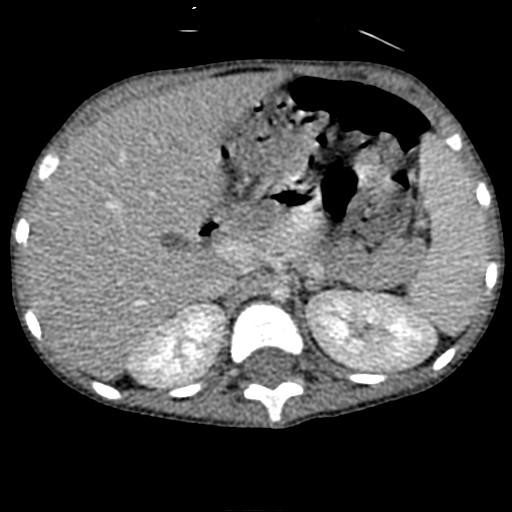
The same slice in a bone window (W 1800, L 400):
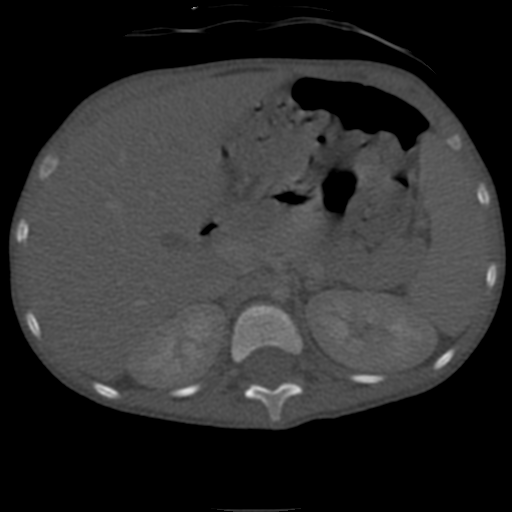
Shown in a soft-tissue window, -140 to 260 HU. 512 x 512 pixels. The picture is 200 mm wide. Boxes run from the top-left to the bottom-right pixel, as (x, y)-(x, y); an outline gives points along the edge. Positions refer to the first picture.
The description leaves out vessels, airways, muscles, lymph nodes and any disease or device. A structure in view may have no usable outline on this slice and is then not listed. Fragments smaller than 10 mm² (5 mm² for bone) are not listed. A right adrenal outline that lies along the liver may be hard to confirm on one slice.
Axial CT image, female aged 3, IV and oral contrast given.
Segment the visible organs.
Liver: outline (276, 72) (284, 74) (254, 94) (225, 130) (219, 146) (223, 189) (215, 205) (201, 216) (197, 224) (197, 238) (201, 245) (215, 255) (231, 274) (226, 292) (217, 299) (181, 305) (143, 328) (126, 345) (121, 372) (112, 380) (96, 378) (70, 364) (57, 351) (38, 321) (25, 283) (25, 261) (36, 202) (69, 147) (106, 115) (143, 96) (215, 78)
Right kidney: outline (202, 302) (215, 304) (225, 316) (223, 340) (208, 369) (186, 384) (169, 388) (145, 385) (131, 377) (126, 369) (125, 358) (133, 343) (152, 326) (170, 319) (188, 306)
Duodenum: (199, 203)-(251, 241)
Large intestine: outline (265, 94) (277, 95) (297, 113) (318, 121) (321, 146) (316, 159) (305, 169) (249, 176) (234, 170) (227, 163) (224, 145) (232, 123) (249, 104); outline (372, 144) (385, 145) (403, 155) (411, 164) (414, 178) (413, 218) (397, 237) (383, 243) (367, 241) (354, 227) (364, 188) (361, 152)
Spinal canal: (247, 353)-(291, 384)
Stomach: outline (277, 174) (304, 176) (312, 182) (319, 194) (319, 248) (316, 256) (309, 260) (293, 259) (278, 252) (263, 236) (252, 212) (251, 201) (255, 188) (264, 179)
Small intestine: outline (314, 72) (355, 76) (387, 86) (415, 103) (433, 122) (433, 128) (421, 135) (416, 147) (407, 155) (384, 139) (367, 140) (359, 146) (357, 199) (347, 222) (340, 227) (327, 217) (322, 194) (314, 178) (326, 128) (317, 115) (306, 115) (296, 109) (285, 90) (285, 82) (290, 76)
Left kidney: outline (331, 290) (376, 291) (409, 303) (434, 328) (437, 334) (435, 347) (419, 363) (388, 371) (363, 371) (331, 359) (312, 336) (305, 315) (306, 304) (312, 296)
Pancreas: outline (339, 235) (356, 238) (367, 252) (397, 240) (411, 240) (422, 245) (423, 254) (413, 271) (397, 285) (383, 289) (357, 287) (343, 282) (329, 270) (326, 264) (325, 247) (332, 238)
Spleen: outline (428, 134) (444, 142) (461, 160) (471, 180) (484, 227) (485, 265) (479, 295) (466, 327) (454, 335) (440, 331) (406, 294) (407, 285) (432, 242) (432, 227) (419, 190) (420, 147)
Bones: (15, 219)-(28, 244); (25, 311)-(40, 338); (39, 155)-(58, 179); (93, 382)-(119, 398); (172, 384)-(199, 396); outline (257, 304) (278, 307) (288, 315) (296, 326) (296, 331) (301, 339) (302, 346) (298, 353) (286, 351) (273, 345) (263, 345) (251, 351) (240, 361) (234, 360) (231, 350) (236, 322) (242, 312); outline (287, 382) (299, 385) (302, 389) (302, 392) (296, 395) (291, 395) (283, 402) (280, 408) (279, 419) (276, 420) (271, 419) (269, 409) (261, 400) (249, 398) (244, 395) (244, 391) (252, 384) (258, 384) (270, 390) (274, 390) (282, 383); (351, 374)-(383, 384); (434, 349)-(454, 369); (446, 134)-(461, 149); (475, 183)-(490, 206); (485, 263)-(497, 287)
Skin surface: outline (244, 58) (373, 62) (397, 68) (426, 86) (467, 133) (495, 191) (507, 246) (507, 269) (497, 306) (481, 339) (465, 360) (439, 383) (388, 403) (289, 427) (218, 427) (132, 413) (99, 403) (61, 381) (30, 345) (12, 297) (10, 230) (26, 180) (44, 145) (78, 106) (109, 84) (152, 70)